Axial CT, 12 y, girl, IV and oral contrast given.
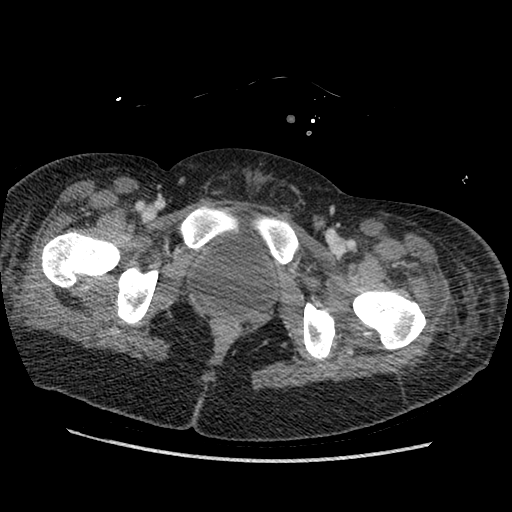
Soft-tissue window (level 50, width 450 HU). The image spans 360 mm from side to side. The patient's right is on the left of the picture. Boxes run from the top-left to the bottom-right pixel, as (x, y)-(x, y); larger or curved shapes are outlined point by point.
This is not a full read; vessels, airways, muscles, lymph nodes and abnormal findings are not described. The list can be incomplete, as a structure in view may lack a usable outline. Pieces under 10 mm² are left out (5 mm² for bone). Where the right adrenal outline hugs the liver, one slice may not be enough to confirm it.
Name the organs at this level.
Urinary bladder, rectum, right proximal femur and left proximal femur.
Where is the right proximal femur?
Outline (65, 234) (83, 236) (114, 245) (119, 252) (117, 263) (109, 270) (99, 274) (86, 273) (75, 267) (71, 271) (76, 277) (73, 284) (63, 286) (55, 283) (43, 268) (43, 253) (51, 241).
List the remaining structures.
- Urinary bladder: outline (231, 232) (242, 232) (253, 237) (268, 254) (275, 272) (277, 296) (269, 307) (254, 315) (232, 316) (212, 311) (196, 300) (188, 286) (190, 269) (198, 256) (210, 243)
- Rectum: (209, 317)-(240, 341)
- Left proximal femur: outline (372, 293) (394, 294) (413, 300) (417, 304) (423, 315) (424, 324) (414, 339) (402, 347) (388, 348) (382, 343) (381, 335) (355, 314) (353, 303) (356, 297)
- Other bones: (72, 268)-(80, 274); (117, 268)-(157, 323); (181, 208)-(235, 248); (257, 218)-(298, 263); (303, 303)-(334, 358)
- Skin surface: outline (222, 148) (275, 154) (311, 168) (352, 196) (426, 206) (445, 212) (474, 230) (491, 248) (510, 283) (501, 326) (484, 366) (454, 392) (380, 425) (324, 439) (290, 443) (214, 441) (193, 431) (154, 427) (108, 413) (38, 385) (20, 354) (1, 295) (1, 217) (13, 186) (33, 170) (77, 154) (129, 154) (168, 167) (194, 154)